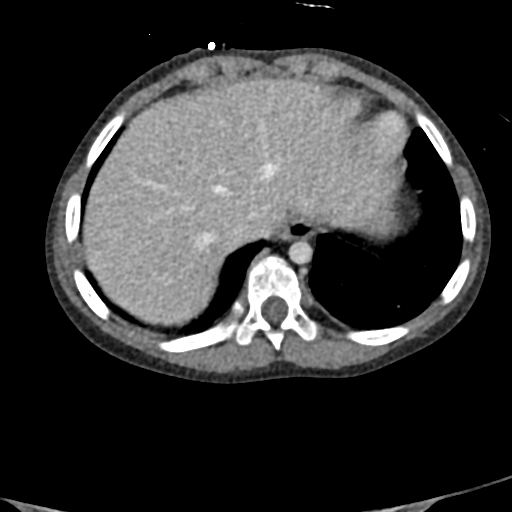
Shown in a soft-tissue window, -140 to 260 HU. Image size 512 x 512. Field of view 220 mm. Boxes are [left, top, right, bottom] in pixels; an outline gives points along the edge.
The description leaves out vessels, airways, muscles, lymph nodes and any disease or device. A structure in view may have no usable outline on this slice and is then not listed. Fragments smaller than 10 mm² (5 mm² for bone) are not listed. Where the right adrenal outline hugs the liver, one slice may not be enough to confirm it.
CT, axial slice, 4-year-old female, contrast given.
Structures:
| Structure | Location |
|---|---|
| Spinal canal | [260, 297, 288, 324] |
| Right lung | [98, 142, 112, 165]; outline 251,245 257,245 259,248 250,260 243,280 234,298 225,310 207,327 200,330 196,329 194,323 206,312 218,292 226,261 237,251 |
| Left lung | outline 416,129 425,135 439,157 457,199 461,244 455,268 427,304 402,321 372,326 345,321 316,296 310,284 318,243 323,238 339,243 365,271 389,272 403,277 398,266 409,260 424,242 431,219 427,189 410,170 406,151 with a hole 335,273 344,281 344,287 337,292 330,279 with a hole 355,277 362,281 367,291 373,289 391,303 401,303 402,307 399,310 389,309 388,316 384,318 384,306 381,303 378,308 370,294 361,294 |
| Heart | outline 345,88 369,96 371,98 370,106 373,109 392,108 407,118 409,133 405,146 399,155 385,157 376,154 364,147 353,136 344,121 337,102 338,92 |
| Esophagus | [277, 216, 315, 241] |
| Liver | outline 250,79 338,85 335,102 352,138 380,158 405,156 407,165 401,183 360,226 325,229 310,217 288,214 277,225 272,237 253,240 224,258 212,299 195,319 167,327 146,323 108,297 86,260 83,229 96,179 126,129 151,105 177,94 |
| Stomach | outline 398,190 401,194 405,216 405,226 399,236 395,239 384,242 348,230 350,228 360,228 366,225 371,220 378,207 |
| Bones | [65, 195, 79, 241]; outline 76,271 80,272 83,275 106,307 107,313 104,318 99,316 88,305 80,293 74,277; outline 118,116 122,117 119,126 96,158 91,164 88,165 88,155 94,142 104,128; outline 232,324 234,324 235,327 228,336 209,345 179,352 168,351 161,346 162,343 170,342 186,336 199,334 218,326 226,328; outline 271,256 282,260 297,278 297,288 300,293 298,303 307,319 314,324 315,335 312,339 305,339 292,328 282,328 281,324 288,315 288,304 282,297 272,293 260,305 260,314 269,325 269,329 258,328 254,330 249,342 241,344 237,340 237,330 250,310 248,299 250,273 254,267; [268, 333, 282, 348]; [350, 328, 407, 345]; outline 418,115 421,115 426,118 440,134 449,152 449,163 442,158 430,138 420,125 418,121; [442, 261, 469, 302]; [461, 198, 475, 239] |
| Skin surface | outline 221,46 263,50 327,48 353,54 404,80 435,111 475,171 487,204 491,230 483,280 471,306 454,327 426,347 359,375 210,383 158,373 123,361 95,345 70,320 50,282 44,240 52,199 72,155 108,103 135,78 189,50 |